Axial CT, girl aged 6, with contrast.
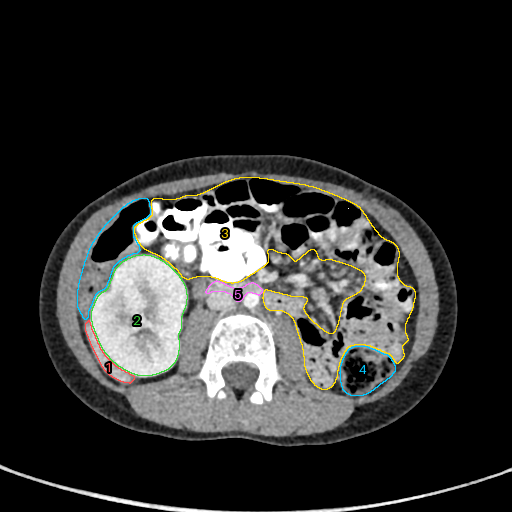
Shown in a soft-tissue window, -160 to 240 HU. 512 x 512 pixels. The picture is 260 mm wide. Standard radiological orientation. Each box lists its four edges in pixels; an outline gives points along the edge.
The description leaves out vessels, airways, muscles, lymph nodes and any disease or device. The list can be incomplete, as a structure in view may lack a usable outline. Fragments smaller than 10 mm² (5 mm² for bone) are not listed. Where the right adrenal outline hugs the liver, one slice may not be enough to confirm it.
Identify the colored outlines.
1: liver
2: right kidney
3: small intestine
4: large intestine
5: duodenum
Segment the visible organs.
Liver: outline (88, 320) (90, 322) (91, 328) (97, 342) (104, 354) (116, 366) (134, 376) (134, 379) (130, 383) (120, 381) (112, 377) (103, 369) (90, 344) (85, 331) (85, 323)
Duodenum: outline (216, 280) (234, 288) (242, 287) (248, 283) (253, 282) (262, 289) (262, 292) (259, 295) (248, 292) (240, 301) (236, 301) (229, 293) (224, 291) (212, 291) (206, 293) (205, 291) (208, 286)
Small intestine: outline (239, 177) (305, 184) (344, 198) (359, 206) (378, 233) (397, 246) (397, 275) (415, 291) (413, 307) (405, 324) (408, 340) (402, 346) (404, 356) (398, 363) (388, 353) (369, 345) (351, 345) (340, 360) (333, 385) (321, 389) (314, 385) (306, 372) (302, 345) (293, 319) (281, 310) (269, 310) (264, 305) (265, 289) (306, 297) (305, 312) (321, 328) (332, 333) (343, 301) (364, 284) (364, 274) (350, 265) (331, 259) (321, 260) (313, 249) (296, 261) (285, 253) (269, 249) (268, 262) (241, 281) (231, 283) (210, 276) (186, 279) (167, 261) (144, 249) (138, 242) (134, 227) (152, 214) (153, 198) (175, 199) (196, 195)
Large intestine: outline (138, 198) (147, 198) (150, 206) (150, 214) (133, 226) (133, 236) (140, 250) (123, 258) (113, 267) (106, 287) (95, 295) (88, 311) (88, 317) (84, 319) (77, 307) (77, 289) (88, 250) (104, 225) (123, 206); left=339, top=346, right=395, bottom=395
Right kidney: outline (142, 254) (168, 264) (183, 281) (187, 294) (178, 334) (177, 358) (168, 369) (152, 375) (137, 375) (113, 362) (102, 349) (91, 321) (94, 302) (108, 287) (115, 268) (127, 258)
Bones: outline (238, 314) (265, 323) (273, 340) (275, 366) (279, 376) (271, 387) (271, 398) (269, 400) (263, 398) (260, 404) (250, 399) (257, 391) (255, 384) (260, 374) (259, 368) (252, 362) (232, 360) (221, 368) (224, 385) (220, 390) (225, 395) (221, 398) (218, 397) (217, 392) (210, 397) (207, 385) (200, 377) (216, 325) (220, 320)
Skin surface: outline (208, 155) (290, 155) (323, 162) (391, 193) (430, 227) (453, 273) (457, 300) (455, 333) (447, 360) (435, 383) (404, 415) (369, 433) (317, 445) (275, 445) (236, 438) (183, 440) (144, 433) (115, 423) (87, 406) (65, 384) (50, 359) (40, 325) (40, 285) (46, 262) (60, 234) (87, 205) (134, 176) (169, 162)